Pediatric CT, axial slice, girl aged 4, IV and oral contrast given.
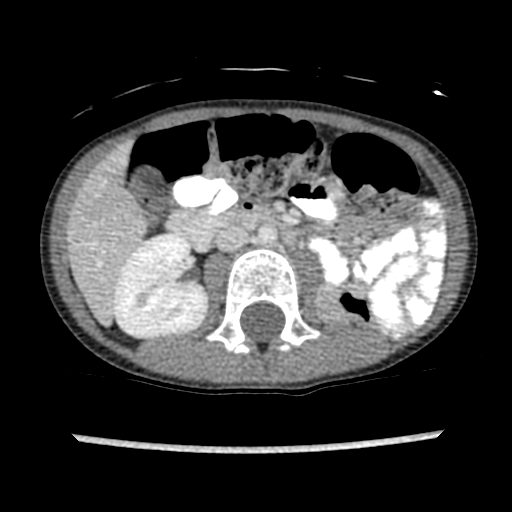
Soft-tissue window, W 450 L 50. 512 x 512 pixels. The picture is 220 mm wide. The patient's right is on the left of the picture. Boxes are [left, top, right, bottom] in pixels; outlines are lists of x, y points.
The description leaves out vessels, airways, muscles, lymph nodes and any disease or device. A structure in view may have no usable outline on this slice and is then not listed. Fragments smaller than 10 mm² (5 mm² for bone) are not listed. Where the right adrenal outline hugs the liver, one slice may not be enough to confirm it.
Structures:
Spinal canal: [240, 301, 285, 342]. The liver is at outline 122,139 131,142 125,168 125,187 141,212 145,228 119,271 113,291 112,320 107,326 94,314 76,283 67,253 66,226 82,184; 15.7 cm². Gallbladder: [130, 166, 165, 213]; 2.3 cm². Duodenum: outline 245,201 252,201 268,208 276,214 278,220 291,226 295,231 293,245 285,245 279,238 277,228 266,222 255,230 239,224 228,225 221,230 213,246 206,251 199,251 185,236 165,229 167,219 174,212 191,210 221,216 231,212; 5.6 cm². The small intestine is at [173, 175, 250, 212]; outline 311,177 331,180 358,211 381,217 430,197 440,202 446,230 441,288 430,316 411,336 395,341 380,332 374,322 371,302 361,287 327,286 320,261 307,244 298,216 286,201 286,193 295,182; 32.2 cm². Large intestine: outline 248,112 283,113 379,135 409,154 429,176 436,192 401,209 379,215 360,209 336,181 323,174 298,176 277,193 265,194 219,174 199,173 168,182 162,170 152,162 140,163 130,172 128,169 132,147 148,132; [338, 288, 370, 323]; 35.0 cm². The right kidney is at outline 165,233 183,237 195,256 193,275 206,292 206,316 198,326 181,333 146,339 134,337 120,328 115,317 118,279 125,262 138,245; 14.1 cm². Bones: outline 262,249 283,256 291,266 296,282 300,318 319,335 305,339 299,345 283,340 280,337 285,325 282,309 271,301 261,299 248,304 240,314 239,322 244,334 242,343 249,350 236,353 228,350 222,341 209,340 207,337 224,319 234,262 249,251. The skin surface is at outline 217,100 313,102 338,106 412,130 449,159 469,194 476,225 477,257 467,297 453,320 437,337 403,361 362,377 304,389 199,390 145,379 120,370 99,358 74,336 50,299 40,257 43,214 59,174 81,148 114,128 174,106.